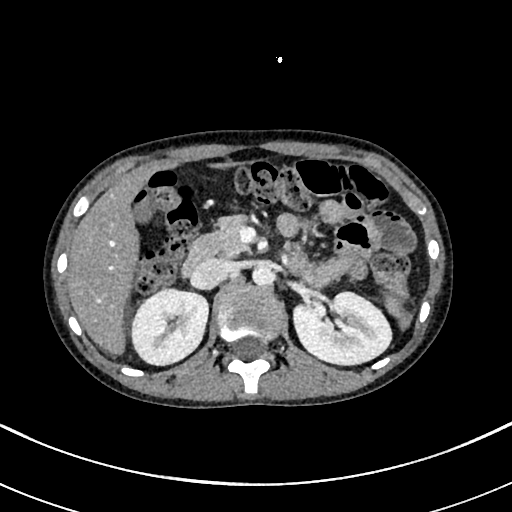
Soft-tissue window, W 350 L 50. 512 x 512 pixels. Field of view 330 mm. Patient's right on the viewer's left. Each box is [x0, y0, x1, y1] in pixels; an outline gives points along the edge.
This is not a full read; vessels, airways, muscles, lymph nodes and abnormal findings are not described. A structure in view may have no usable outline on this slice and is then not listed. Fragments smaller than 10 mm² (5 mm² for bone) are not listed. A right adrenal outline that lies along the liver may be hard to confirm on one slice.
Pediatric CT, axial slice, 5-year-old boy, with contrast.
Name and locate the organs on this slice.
| Structure | Location |
|---|---|
| Liver | outline 174,162 177,163 174,167 152,171 130,201 133,226 138,233 138,248 123,309 124,348 119,354 111,353 90,337 72,306 67,283 72,240 84,216 107,190 144,168; [208, 162, 245, 167] |
| Right kidney | outline 165,289 201,295 207,302 208,313 197,346 178,361 157,365 139,356 132,343 131,332 134,317 141,305 |
| Gallbladder | outline 140,205 146,205 151,209 150,218 143,222 138,221 133,214 134,209 |
| Large intestine | outline 162,169 177,172 180,183 194,188 193,199 202,224 191,242 191,247 177,263 174,282 159,286 149,295 143,295 135,288 138,258 145,250 157,250 162,245 166,234 165,216 162,211 154,210 148,204 134,205 133,199 150,176; outline 257,160 269,161 278,169 285,166 292,167 303,186 317,199 317,202 307,211 297,211 280,200 272,204 261,204 255,200 251,191 244,195 238,193 234,187 236,169 239,166 248,167; outline 390,252 396,252 407,256 411,263 407,273 409,295 404,302 397,299 383,286 376,283 370,266 370,259 373,255 |
| Duodenum | outline 192,249 199,252 201,257 193,268 191,274 187,277 183,277 182,266 188,253 |
| Pancreas | outline 235,215 244,215 247,217 247,222 239,230 239,238 247,245 245,249 224,250 209,256 205,256 199,250 193,247 193,243 199,237 213,232 216,229 217,223 221,218 |
| Spinal canal | outline 245,338 255,339 262,344 263,350 259,355 253,358 242,358 233,352 233,345 237,341 |
| Small intestine | outline 282,213 296,214 299,215 303,220 303,225 301,229 292,237 285,237 277,227 276,218 278,215; outline 308,158 358,164 380,179 389,193 382,207 395,212 410,225 416,237 414,250 410,253 381,248 368,257 368,271 364,279 345,274 320,289 308,286 294,275 287,266 285,254 288,249 297,248 314,261 328,260 336,253 336,227 321,221 318,209 324,200 340,202 342,197 338,194 316,195 303,183 294,163 |
| Left kidney | outline 341,292 354,293 374,305 384,316 391,332 386,348 361,363 337,364 316,356 302,343 294,323 296,307 308,304 334,330 340,330 348,323 347,318 340,315 333,304 334,298 |
| Spleen | outline 385,294 396,300 410,314 411,319 409,325 404,330 401,329 398,321 386,309 383,297 |
| Bones | [57, 254, 66, 272]; [69, 317, 81, 334]; [74, 197, 87, 215]; [122, 367, 142, 376]; outline 224,326 230,331 236,331 243,328 255,333 247,333 231,341 228,341 221,335 221,330; outline 235,359 245,364 251,363 257,359 263,359 269,364 267,370 259,376 257,382 257,390 254,393 248,393 245,390 243,378 237,372 232,372 228,369 229,364; [372, 358, 389, 368]; [420, 302, 429, 321]; [428, 240, 438, 258] |
| Skin surface | outline 278,128 332,132 376,144 403,163 434,196 449,231 453,282 447,314 433,341 410,367 389,383 357,397 318,405 174,407 134,399 103,384 75,359 60,339 44,293 46,244 54,220 68,195 101,162 138,144 211,130 |